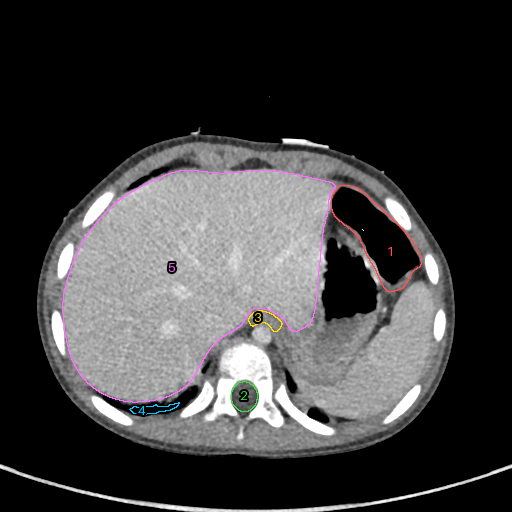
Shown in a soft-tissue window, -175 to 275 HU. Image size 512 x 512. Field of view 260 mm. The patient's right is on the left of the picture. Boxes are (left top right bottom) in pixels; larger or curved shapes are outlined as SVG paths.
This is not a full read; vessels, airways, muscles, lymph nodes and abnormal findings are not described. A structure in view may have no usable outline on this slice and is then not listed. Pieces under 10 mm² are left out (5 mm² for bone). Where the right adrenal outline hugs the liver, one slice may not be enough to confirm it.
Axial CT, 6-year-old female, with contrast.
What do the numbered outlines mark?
1: large bowel
2: vertebral canal
3: esophagus
4: right lung
5: liver
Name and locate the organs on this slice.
Vertebral canal: (231 381 257 411)
Right lung: (129 402 179 415)
Esophagus: outline M258 310L269 312L277 317L282 323L280 328L277 331H273L264 322L258 323L253 326L250 325L248 321L249 316L253 312Z; area 1.2 cm²
Liver: outline M179 170L218 173L273 170L317 178L335 185L329 195L323 227L313 317L305 327L292 331L276 313L254 308L239 327L210 348L190 382L179 391L149 401L115 399L87 383L71 359L62 313L66 280L83 239L116 201L158 177Z; area 115.2 cm²
Spleen: outline M417 281L428 288L433 311L426 360L410 387L386 409L364 417L334 415L314 404L300 389L299 381L320 386L340 381L370 342L389 326L399 298Z; area 20.8 cm²
Stomach: outline M331 234L345 238L361 251L379 284L380 305L371 331L347 370L333 381L313 383L297 371L278 332L283 327L291 333L301 332L316 321L324 242Z; area 21.6 cm²
Large bowel: outline M340 185H350L361 190L412 240L420 255L421 264L411 273L402 288L387 291L383 287L358 237L334 216L331 197Z; area 12.2 cm²
Bone: (52 312 63 351); (58 245 73 277); outline M107 192H110L112 194L109 203L91 223L88 225H84V217L90 207L99 197Z; outline M94 397L100 398L127 416L130 420V423L127 425L119 423L102 413L94 405L92 401Z; outline M241 344L254 345L266 355L274 393L283 386L289 400L301 412L327 426L332 432L325 435L308 429L274 397L273 404L282 418L279 426L271 425L261 417H252L250 414L258 403L259 395L256 386L248 379L238 380L231 388L229 398L235 414L220 413L208 419L207 416L214 408L216 400L214 395L205 407L191 415L183 416V411L200 394L205 384H209L215 390L220 379L229 376L221 366L222 358L226 351Z; outline M389 199L398 203L405 211L410 222V226L407 229L398 223L388 209L386 202Z; outline M415 386L419 388V392L411 405L404 412L391 421H386V418L403 397Z; (425 255 437 282); (434 311 445 339)
Body surface (skin): outline M191 133L262 142L304 139L323 144L381 171L412 204L447 263L453 287L454 325L447 363L435 391L418 415L399 432L368 447L310 457L189 455L151 448L116 435L79 409L63 390L46 357L37 318L38 282L48 246L69 211L120 163L147 146Z